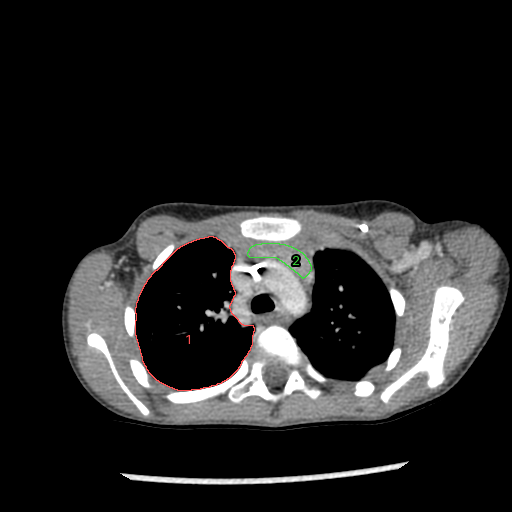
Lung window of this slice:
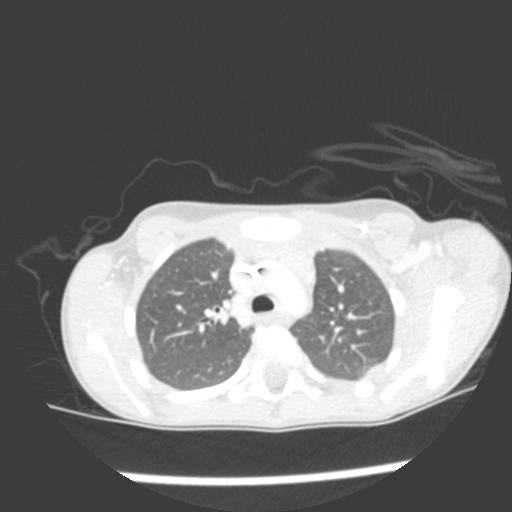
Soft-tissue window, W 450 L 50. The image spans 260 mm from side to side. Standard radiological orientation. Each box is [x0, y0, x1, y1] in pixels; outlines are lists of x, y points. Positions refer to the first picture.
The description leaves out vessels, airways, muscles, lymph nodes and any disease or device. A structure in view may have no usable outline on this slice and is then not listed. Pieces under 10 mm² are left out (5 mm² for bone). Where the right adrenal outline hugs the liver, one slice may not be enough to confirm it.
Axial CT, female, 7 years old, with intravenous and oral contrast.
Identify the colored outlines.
1: right lung
2: thymus
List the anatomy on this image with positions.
The right lung is at outline 208,236 221,240 235,254 230,271 235,295 229,307 242,324 253,325 252,345 238,369 221,383 200,389 177,390 156,380 142,361 135,335 136,302 147,279 177,248. Thymus: outline 261,243 285,244 299,250 308,259 311,265 311,270 305,277 302,278 296,272 275,257 249,257 247,255 249,248 255,244. Esophagus at [261, 312, 286, 325]. Spinal canal at outline 272,364 280,366 286,372 286,379 280,385 270,385 265,381 264,378 266,368. Left lung at outline 325,250 346,252 365,263 383,285 393,308 393,337 387,356 370,365 356,379 323,373 291,331 298,320 312,311 316,283 314,257. Skeleton at outline 91,333 98,334 104,340 117,374 129,391 148,410 148,413 146,415 140,411 123,390 116,379 105,355 98,349 88,345 87,337; [124, 307, 134, 335]; [130, 360, 149, 387]; [153, 245, 173, 268]; outline 245,360 248,366 247,372 233,385 235,386 241,383 250,375 254,363 262,362 262,380 267,390 272,395 278,396 275,400 265,399 258,395 248,395 238,402 235,402 229,397 230,387 223,392 196,402 175,403 167,397 169,394 174,392 200,390 222,384 239,370; outline 260,217 284,218 295,220 299,224 300,229 293,236 287,239 275,241 266,239 256,239 243,235 240,225 246,220; outline 271,326 278,326 283,328 292,338 299,355 299,360 297,363 288,363 278,355 272,355 268,353 259,345 259,335; outline 293,371 296,371 299,374 303,380 305,387 308,390 316,390 319,392 319,394 315,398 309,396 302,389 294,389 289,394 284,394 285,386 290,374; [307, 365, 323, 381]; [355, 381, 374, 396]; outline 442,286 457,289 463,297 463,300 451,316 449,324 448,347 442,367 443,380 436,386 430,387 427,383 429,379 428,373 419,371 398,388 385,402 381,398 385,389 411,369 421,359 427,349 434,297 437,289; [386, 348, 400, 370]; [390, 289, 405, 315]. Outer skin contour at outline 364,200 392,202 430,221 458,220 476,224 486,230 510,257 510,296 501,315 473,363 443,395 374,424 344,423 282,430 153,427 110,411 78,379 66,352 62,329 64,296 70,278 87,254 119,237 146,210 177,202 285,206.